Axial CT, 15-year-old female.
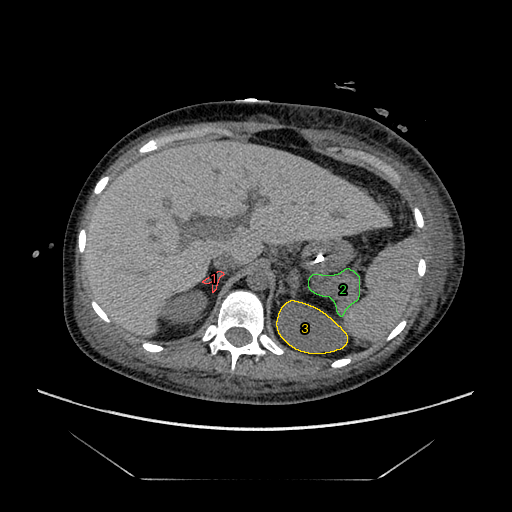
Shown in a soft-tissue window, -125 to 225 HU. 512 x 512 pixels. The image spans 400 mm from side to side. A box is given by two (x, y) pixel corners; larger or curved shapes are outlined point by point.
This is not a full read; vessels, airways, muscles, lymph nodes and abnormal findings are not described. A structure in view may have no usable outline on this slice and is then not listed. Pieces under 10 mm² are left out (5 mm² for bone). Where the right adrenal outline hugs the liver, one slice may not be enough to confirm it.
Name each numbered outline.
1: right adrenal gland
2: pancreas
3: left kidney
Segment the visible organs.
- Liver: outline (214, 141) (266, 146) (308, 160) (366, 194) (385, 211) (391, 225) (283, 244) (262, 241) (261, 252) (245, 263) (223, 251) (209, 259) (207, 270) (198, 282) (163, 301) (157, 312) (153, 335) (136, 335) (112, 321) (91, 288) (86, 254) (94, 209) (109, 187) (136, 163) (171, 148)
- Right kidney: (159, 290)-(208, 325)
- Right adrenal gland: outline (217, 271) (221, 271) (224, 274) (219, 278) (216, 289) (212, 292) (212, 283) (204, 283) (202, 281)
- Spinal canal: (226, 327)-(250, 345)
- Left adrenal gland: (275, 279)-(287, 300)
- Left kidney: outline (290, 300) (308, 304) (325, 313) (346, 333) (346, 344) (340, 349) (325, 353) (308, 353) (289, 345) (278, 333) (276, 321) (281, 307)
- Stomach: (300, 239)-(355, 272)
- Pancreas: outline (346, 268) (353, 270) (359, 276) (359, 296) (358, 299) (345, 310) (343, 315) (340, 316) (336, 311) (334, 302) (328, 296) (316, 294) (309, 289) (308, 279) (312, 274) (333, 275)
- Spleen: outline (411, 239) (418, 244) (417, 266) (409, 295) (398, 319) (384, 335) (374, 341) (353, 335) (346, 325) (344, 316) (354, 303) (369, 293) (365, 277) (371, 264) (384, 250)
- Skeleton: (78, 231)-(85, 250); (92, 303)-(107, 320); (95, 178)-(107, 193); (141, 141)-(155, 151); (144, 344)-(161, 351); outline (234, 292) (248, 292) (257, 298) (263, 315) (263, 325) (259, 335) (268, 337) (281, 350) (281, 353) (274, 353) (267, 348) (261, 342) (259, 336) (257, 343) (262, 352) (242, 353) (237, 357) (233, 366) (232, 354) (228, 350) (218, 349) (214, 352) (212, 350) (210, 345) (215, 337) (213, 336) (205, 340) (203, 338) (204, 335) (210, 326) (218, 324) (222, 304) with a hole (234, 325) (245, 327) (251, 333) (253, 340) (241, 347) (233, 346) (225, 338) (224, 333) (229, 327); (333, 359)-(349, 367); (388, 322)-(405, 338); (415, 210)-(423, 226); (418, 260)-(425, 275)
- Outer skin contour: outline (244, 99) (321, 106) (384, 119) (396, 127) (431, 166) (446, 189) (461, 224) (464, 246) (461, 277) (453, 299) (438, 323) (385, 373) (354, 389) (324, 399) (290, 405) (248, 405) (169, 393) (95, 362) (76, 344) (66, 324) (62, 277) (64, 236) (76, 199) (96, 165) (119, 140) (153, 118) (195, 104)